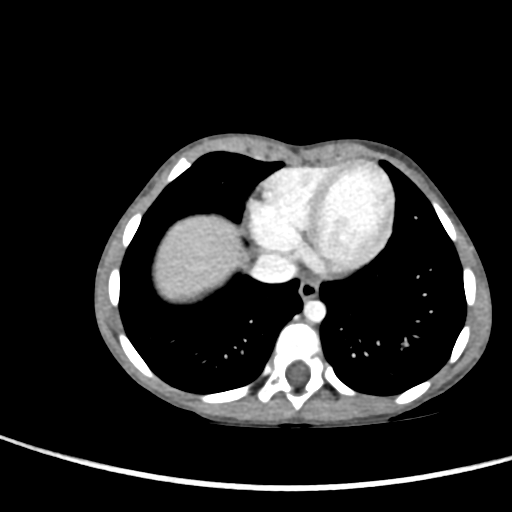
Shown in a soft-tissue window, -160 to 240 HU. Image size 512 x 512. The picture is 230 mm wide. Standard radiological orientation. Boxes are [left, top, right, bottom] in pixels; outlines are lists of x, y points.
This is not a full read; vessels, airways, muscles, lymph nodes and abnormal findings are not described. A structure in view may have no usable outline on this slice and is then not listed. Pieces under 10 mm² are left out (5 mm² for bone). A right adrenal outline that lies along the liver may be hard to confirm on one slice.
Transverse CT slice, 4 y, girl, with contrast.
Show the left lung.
Outline 384,163 398,170 425,197 451,241 461,267 465,316 449,356 432,375 397,393 380,395 347,385 326,358 320,329 328,315 328,305 320,296 320,288 327,282 340,282 360,273 378,257 392,237 396,190 383,167 with a hole 405,335 411,346 401,352 399,342.
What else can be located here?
Spinal canal: [286, 361, 309, 386]
Right lung: outline 213,152 238,154 257,162 280,165 246,193 237,220 221,211 208,209 186,213 163,230 147,265 147,279 153,295 170,308 193,308 207,302 242,276 262,284 287,284 294,280 298,283 296,291 301,308 277,332 269,356 254,379 238,387 200,393 165,381 130,340 120,312 120,271 144,215 164,189 199,158
Heart: outline 357,158 369,160 381,168 389,178 393,193 389,236 374,256 343,274 320,277 293,257 253,243 246,226 247,206 253,193 266,179 285,167 330,167
Esophagus: [299, 279, 317, 299]
Liver: outline 200,215 223,218 235,225 243,239 247,260 230,278 206,295 190,302 173,302 163,297 155,285 154,262 167,231 182,219
Bones: [108, 270, 119, 305]; outline 121,335 129,341 148,368 151,373 151,376 147,376 141,372 130,361 123,350 120,342; [123, 214, 140, 245]; [168, 158, 189, 180]; [203, 387, 247, 403]; outline 292,324 305,324 315,333 318,349 310,357 318,358 322,364 321,385 297,409 287,394 298,397 305,394 307,392 306,385 311,376 310,366 300,358 294,359 285,368 285,379 290,386 288,392 278,390 267,401 262,401 258,396 274,370 274,358 277,354 276,347 280,335 286,327; [325, 367, 353, 395]; [396, 382, 429, 403]; [434, 203, 456, 239]; [451, 327, 469, 361]; [464, 269, 475, 304]
Skin surface: outline 233,134 257,135 298,144 339,139 368,140 401,154 421,172 466,234 489,290 491,324 487,342 476,362 461,378 420,405 378,423 341,427 244,427 209,421 157,395 127,372 106,344 95,312 96,275 108,240 128,209 172,156 202,140